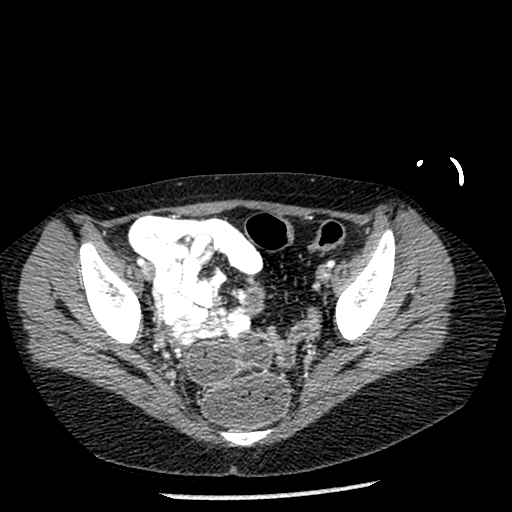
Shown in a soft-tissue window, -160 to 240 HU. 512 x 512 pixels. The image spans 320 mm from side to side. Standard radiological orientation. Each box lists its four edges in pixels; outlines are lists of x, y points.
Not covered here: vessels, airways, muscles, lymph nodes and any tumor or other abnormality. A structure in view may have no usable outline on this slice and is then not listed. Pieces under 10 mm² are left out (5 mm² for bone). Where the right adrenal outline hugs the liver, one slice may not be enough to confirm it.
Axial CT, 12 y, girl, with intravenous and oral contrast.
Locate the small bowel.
Outline (147, 215) (193, 221) (218, 218) (233, 226) (257, 250) (263, 265) (254, 279) (244, 286) (245, 296) (240, 301) (250, 321) (248, 329) (236, 335) (198, 339) (185, 350) (176, 345) (164, 324) (162, 298) (154, 284) (154, 265) (132, 249) (127, 237) (130, 226).
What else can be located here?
- Large bowel: outline (310, 304) (320, 308) (323, 330) (317, 338) (297, 345) (292, 367) (282, 368) (274, 360) (265, 369) (245, 369) (231, 379) (213, 385) (197, 384) (188, 378) (185, 359) (193, 344) (209, 339) (232, 338) (272, 324) (284, 339) (294, 324) (304, 317); left=242, top=282, right=265, bottom=316; left=243, top=210, right=293, bottom=251; left=307, top=219, right=345, bottom=253
- Rectum: outline (257, 372) (276, 374) (289, 384) (291, 392) (289, 405) (276, 421) (256, 429) (235, 429) (216, 425) (202, 415) (200, 401) (205, 392) (238, 377)
- Bone: outline (86, 243) (90, 243) (95, 248) (102, 261) (132, 290) (138, 300) (140, 305) (139, 325) (136, 336) (129, 343) (119, 342) (109, 335) (92, 313) (81, 274) (80, 248); outline (266, 430) (270, 431) (260, 439) (250, 444) (243, 445) (236, 444) (226, 439) (222, 435) (223, 432) (243, 433); outline (386, 231) (390, 231) (393, 236) (394, 268) (384, 304) (361, 335) (355, 339) (346, 339) (336, 322) (337, 301) (342, 292) (368, 264)
- Body surface (skin): outline (247, 172) (335, 176) (382, 184) (408, 196) (435, 222) (471, 248) (497, 283) (503, 300) (503, 318) (487, 363) (467, 398) (449, 416) (387, 449) (332, 467) (276, 478) (219, 478) (164, 475) (111, 463) (88, 448) (64, 424) (32, 379) (1, 297) (1, 250) (59, 207) (82, 196) (184, 176)